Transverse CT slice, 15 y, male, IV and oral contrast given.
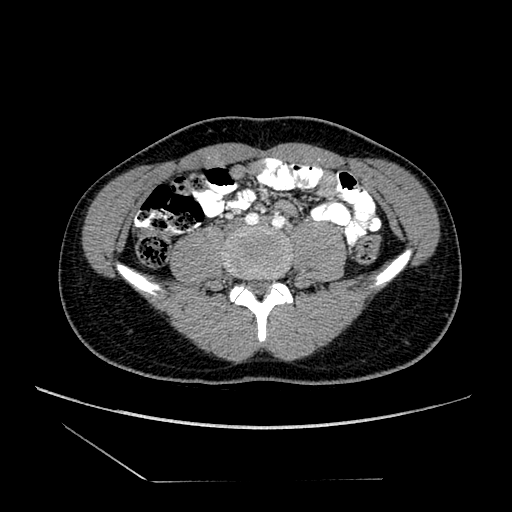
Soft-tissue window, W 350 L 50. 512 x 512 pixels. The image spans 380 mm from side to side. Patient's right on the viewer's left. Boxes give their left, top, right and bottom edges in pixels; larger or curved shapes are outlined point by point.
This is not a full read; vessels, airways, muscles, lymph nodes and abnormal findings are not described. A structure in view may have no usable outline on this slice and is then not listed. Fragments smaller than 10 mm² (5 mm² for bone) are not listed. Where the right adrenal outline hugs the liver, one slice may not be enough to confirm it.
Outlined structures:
The large bowel is at outline (194, 171) (203, 174) (207, 183) (206, 189) (191, 192) (201, 207) (205, 220) (195, 229) (174, 235) (171, 238) (168, 262) (162, 267) (149, 269) (140, 263) (134, 251) (131, 233) (134, 216) (144, 198) (157, 185) (179, 174); outline (366, 234) (379, 235) (381, 237) (381, 248) (377, 258) (371, 264) (361, 265) (355, 260) (352, 253) (352, 249) (356, 239); area 29.9 cm². Small bowel: outline (263, 158) (351, 173) (375, 201) (381, 223) (379, 227) (358, 235) (349, 252) (340, 225) (316, 220) (309, 215) (309, 209) (324, 200) (323, 197) (298, 189) (275, 190) (262, 184) (256, 186) (255, 201) (248, 209) (224, 211) (215, 217) (207, 217) (193, 193) (208, 189) (208, 179) (202, 170); area 41.9 cm². The bone is at outline (119, 265) (124, 266) (142, 276) (157, 287) (150, 292) (140, 289) (121, 273) (118, 268); outline (275, 283) (283, 284) (288, 289) (292, 300) (289, 303) (284, 302) (282, 304) (276, 304) (270, 310) (266, 317) (266, 336) (262, 341) (260, 341) (257, 333) (257, 319) (255, 314) (247, 306) (237, 304) (232, 301) (230, 299) (230, 293) (235, 287) (242, 287) (251, 292) (255, 299) (261, 303) (270, 293) (272, 285); outline (406, 252) (409, 253) (409, 256) (407, 261) (400, 270) (388, 280) (379, 284) (377, 282) (377, 277) (393, 261). Body surface (skin): outline (223, 116) (306, 116) (333, 122) (396, 152) (430, 178) (443, 196) (455, 227) (461, 261) (461, 287) (447, 329) (425, 356) (400, 371) (342, 385) (298, 385) (277, 381) (205, 385) (133, 375) (100, 359) (78, 338) (64, 312) (58, 285) (62, 241) (78, 201) (100, 177) (147, 146) (195, 122).